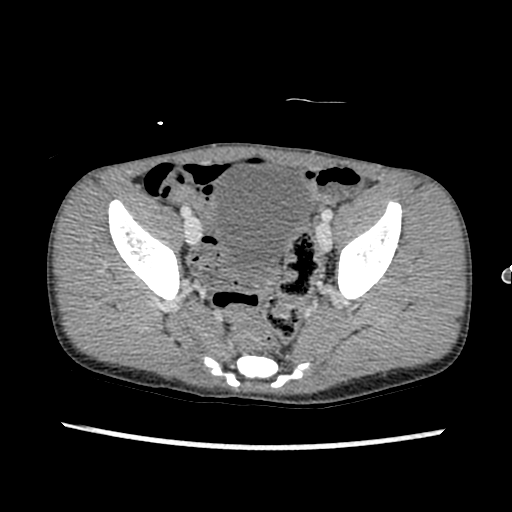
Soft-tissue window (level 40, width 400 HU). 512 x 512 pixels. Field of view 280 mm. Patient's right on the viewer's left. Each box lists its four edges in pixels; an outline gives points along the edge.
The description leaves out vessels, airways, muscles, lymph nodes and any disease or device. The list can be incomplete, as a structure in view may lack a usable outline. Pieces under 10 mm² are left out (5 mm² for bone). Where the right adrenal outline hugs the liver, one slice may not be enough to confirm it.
CT, axial slice, male aged 7, with intravenous contrast.
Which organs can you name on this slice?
Small intestine, urinary bladder, rectum and large intestine.
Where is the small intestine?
Outline (253, 155) (262, 156) (264, 160) (232, 165) (215, 180) (210, 199) (215, 238) (229, 274) (239, 283) (258, 286) (279, 271) (254, 313) (243, 319) (227, 321) (211, 304) (203, 282) (188, 261) (192, 246) (203, 233) (197, 213) (187, 202) (169, 205) (145, 194) (137, 177) (147, 168) (168, 159) (219, 161); outline (330, 165) (349, 165) (361, 174) (363, 181) (361, 188) (356, 195) (347, 200) (333, 203) (324, 202) (319, 199) (312, 183) (304, 175) (301, 167) (304, 166) (319, 169).
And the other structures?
Urinary bladder: outline (244, 164) (265, 164) (293, 170) (308, 181) (313, 196) (307, 218) (275, 269) (257, 283) (239, 280) (228, 268) (213, 213) (217, 181) (229, 169)
Rectum: outline (251, 317) (260, 318) (262, 323) (276, 342) (276, 344) (273, 347) (260, 350) (247, 350) (238, 347) (234, 343) (231, 336) (230, 328) (232, 325)
Large intestine: outline (306, 227) (311, 229) (317, 243) (320, 257) (319, 274) (303, 322) (288, 341) (283, 341) (267, 327) (262, 316) (262, 305) (276, 283) (288, 250)
Bones: outline (114, 200) (118, 200) (123, 205) (139, 226) (173, 252) (178, 266) (179, 285) (171, 299) (167, 300) (150, 289) (117, 250) (110, 233) (108, 212) (109, 205); left=204, top=357, right=221, bottom=375; left=225, top=373, right=239, bottom=386; outline (246, 355) (270, 359) (277, 365) (277, 370) (267, 377) (246, 376) (239, 370) (237, 364) (237, 361); outline (302, 363) (307, 363) (308, 365) (306, 368) (300, 370) (302, 373) (301, 377) (290, 377) (279, 387) (273, 387) (271, 385) (279, 376) (290, 376) (298, 368) (298, 365); outline (390, 201) (398, 203) (402, 211) (400, 232) (391, 261) (382, 276) (368, 290) (356, 298) (347, 298) (338, 285) (341, 251) (381, 218)
Skin surface: outline (216, 143) (317, 150) (349, 160) (414, 170) (438, 182) (461, 213) (471, 254) (470, 319) (465, 342) (456, 359) (443, 371) (413, 383) (346, 401) (301, 406) (201, 397) (147, 387) (95, 373) (75, 362) (62, 347) (54, 330) (46, 277) (50, 231) (66, 194) (79, 179) (97, 168) (131, 160) (160, 158)